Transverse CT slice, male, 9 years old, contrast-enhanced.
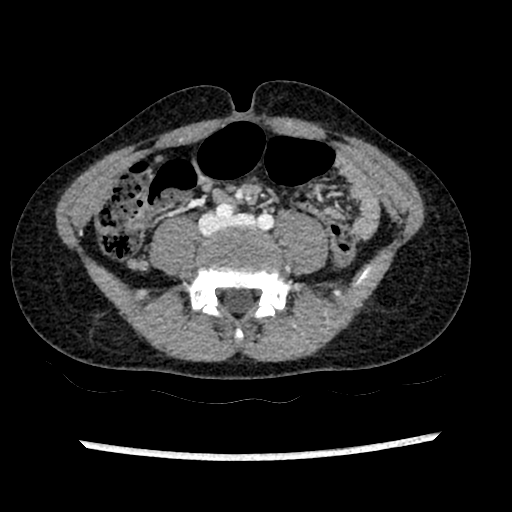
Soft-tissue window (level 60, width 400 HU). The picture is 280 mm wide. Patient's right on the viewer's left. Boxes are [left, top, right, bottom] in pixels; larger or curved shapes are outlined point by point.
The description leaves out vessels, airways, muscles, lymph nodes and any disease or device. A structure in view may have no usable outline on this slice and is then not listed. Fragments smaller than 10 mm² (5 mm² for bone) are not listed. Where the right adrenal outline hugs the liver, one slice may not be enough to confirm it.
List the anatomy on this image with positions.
- Small intestine: outline 173,157 193,158 198,170 215,186 225,183 233,184 235,186 232,196 234,199 240,200 244,196 242,184 246,182 260,183 263,188 255,203 241,206 214,202 206,191 197,188 182,205 153,215 147,203 148,186 157,167 164,160; outline 338,152 349,160 366,179 373,189 380,205 381,212 379,223 375,232 367,242 363,242 358,238 357,233 352,226 360,210 360,203 350,194 346,180 338,173 334,166; about 15.7 cm² on this slice
- Large intestine: outline 141,159 153,167 146,189 146,205 151,216 145,227 139,263 122,264 110,259 100,250 93,218 118,177 132,163; outline 238,119 255,122 269,136 290,135 325,142 334,148 335,162 325,174 296,187 281,187 271,182 261,159 251,172 242,177 229,181 211,179 198,167 196,149 206,136; outline 294,200 308,201 329,218 334,218 350,226 357,238 357,250 353,262 349,267 337,271 332,269 330,265 330,235 326,226 316,216 296,207 292,203; about 36.9 cm² on this slice
- Skeleton: outline 210,269 275,273 288,286 285,303 281,309 277,309 273,314 259,317 256,312 260,303 261,291 256,287 230,286 218,287 215,290 217,299 217,312 215,314 196,309 192,305 189,289 201,270; [236, 330, 241, 337]; [359, 271, 367, 281]
- Outer skin contour: outline 273,81 300,82 331,94 423,162 445,186 463,219 470,252 465,292 447,327 422,349 378,367 316,371 264,379 208,379 109,369 68,357 48,344 33,329 20,308 10,263 18,221 37,188 63,164 173,92 194,86 213,86 243,105 259,87